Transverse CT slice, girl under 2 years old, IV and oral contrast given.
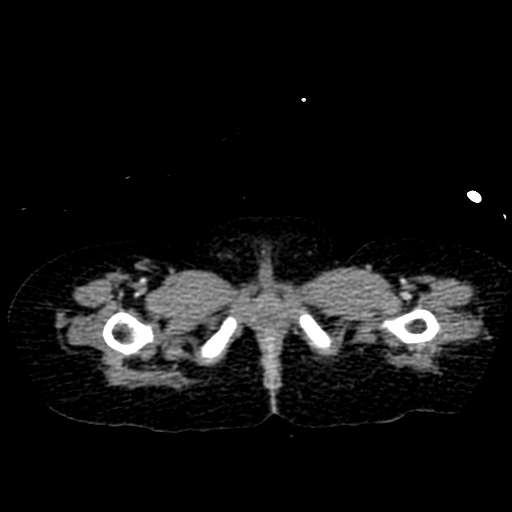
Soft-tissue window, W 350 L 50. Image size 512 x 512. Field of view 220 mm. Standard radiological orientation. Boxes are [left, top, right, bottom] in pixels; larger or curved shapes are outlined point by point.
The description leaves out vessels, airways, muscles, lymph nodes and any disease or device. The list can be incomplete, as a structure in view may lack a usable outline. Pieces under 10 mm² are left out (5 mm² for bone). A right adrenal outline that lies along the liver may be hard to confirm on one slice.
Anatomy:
| Label | Position |
|---|---|
| Right proximal femur | outline 120,312 131,315 144,325 149,326 151,329 152,338 150,342 131,354 122,353 111,348 104,341 102,335 102,331 106,322 114,314; 2.8 cm² |
| Left proximal femur | outline 420,308 423,308 431,313 437,322 439,330 431,339 421,342 404,342 382,324 384,320 399,318; 2.5 cm² |
| Other bones | outline 230,317 235,320 236,324 222,349 218,354 213,357 204,356 202,354 202,348 219,331 224,322; [300, 314, 329, 347] |
| Skin surface | outline 251,215 303,218 318,226 339,250 345,252 383,238 418,238 467,246 508,267 510,303 487,363 464,402 449,412 415,413 365,425 303,428 268,422 240,430 161,432 82,423 61,415 46,401 24,363 10,322 12,300 30,274 61,254 107,242 148,239 177,250 188,250 216,226 |